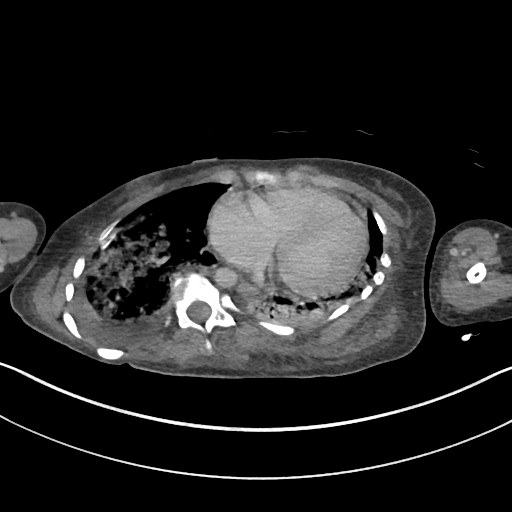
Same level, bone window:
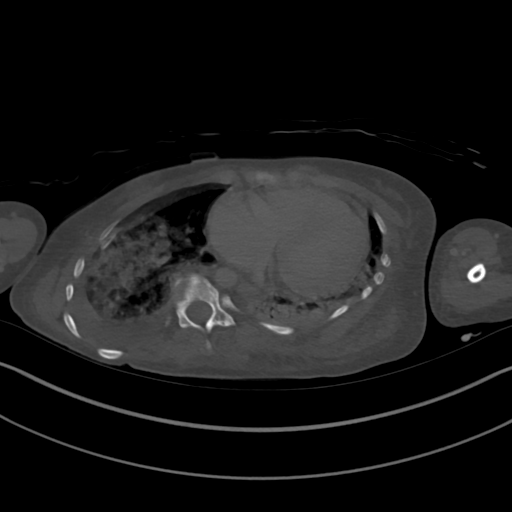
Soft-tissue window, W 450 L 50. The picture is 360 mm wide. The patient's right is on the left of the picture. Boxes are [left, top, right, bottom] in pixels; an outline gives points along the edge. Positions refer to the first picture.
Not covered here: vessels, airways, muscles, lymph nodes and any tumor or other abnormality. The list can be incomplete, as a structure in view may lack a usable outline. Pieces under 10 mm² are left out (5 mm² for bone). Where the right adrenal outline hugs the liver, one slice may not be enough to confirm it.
CT, axial slice, female aged 16, contrast given.
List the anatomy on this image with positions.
Right breast: outline 157,171 160,172 160,175 157,181 147,191 128,199 120,196 124,186 128,182 146,174
Right lung: outline 155,282 160,282 163,286 161,301 157,303 154,307 148,308 148,302 140,305 135,305 133,309 127,310 123,307 126,298 134,293 139,292 139,286 146,290; outline 202,184 220,184 224,191 213,201 207,212 202,230 205,243 197,250 198,254 195,257 190,259 182,257 176,263 170,261 172,243 168,237 168,227 161,219 156,221 151,230 142,227 135,231 135,235 129,234 136,227 150,223 147,220 154,213 151,205 154,201 163,199 178,190
Spinal canal: [187, 302, 211, 322]
Heart: outline 270,185 320,188 343,195 360,206 367,222 367,251 355,275 341,290 322,297 299,297 242,273 215,252 208,238 207,223 217,200 235,187
Esophagus: [237, 282, 260, 298]
Left lung: [368, 217, 381, 254]
Left breast: outline 371,177 378,179 382,186 388,187 397,192 402,198 402,200 400,201 393,199 381,193 378,190 375,182 370,178
Skeleton: [64, 313, 79, 337]; [65, 284, 73, 300]; [73, 259, 84, 277]; [98, 348, 122, 359]; outline 192,274 196,274 204,278 217,290 220,305 222,304 222,298 224,296 228,296 236,308 234,309 224,305 221,307 231,316 234,322 232,325 214,325 208,331 205,324 211,315 212,309 207,302 195,299 188,305 185,313 191,321 202,328 199,329 192,326 183,328 180,326 176,313 176,302 183,298 184,291 187,286 187,278; [257, 174, 272, 180]; outline 261,322 287,326 293,330 289,334 279,334 268,329 262,325; [330, 304, 348, 318]; [361, 286, 371, 299]; [374, 272, 383, 284]; [375, 214, 385, 233]; [381, 254, 389, 266]; [466, 262, 486, 283]
Outer skin contour: outline 297,157 335,158 388,170 417,187 431,204 434,232 424,261 423,276 427,319 420,340 406,355 335,377 224,379 163,375 125,365 99,363 42,335 20,318 9,298 0,292 1,202 29,206 53,228 125,182 156,170 204,158; outline 469,220 492,220 511,227 510,319 455,326 441,322 433,313 429,284 437,244 447,230